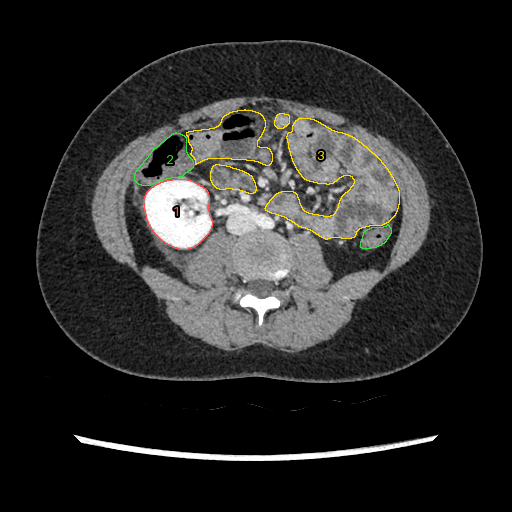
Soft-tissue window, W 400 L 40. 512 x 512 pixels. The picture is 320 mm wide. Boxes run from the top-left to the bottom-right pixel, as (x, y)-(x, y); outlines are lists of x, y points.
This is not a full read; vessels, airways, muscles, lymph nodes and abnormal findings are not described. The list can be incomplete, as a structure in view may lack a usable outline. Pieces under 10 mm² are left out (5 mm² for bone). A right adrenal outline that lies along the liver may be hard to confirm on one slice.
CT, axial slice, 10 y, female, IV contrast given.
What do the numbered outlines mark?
1: right kidney
2: large bowel
3: small bowel
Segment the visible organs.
Large bowel: outline (175, 132) (186, 137) (186, 151) (193, 161) (193, 167) (182, 176) (163, 179) (150, 185) (138, 184) (134, 180) (134, 173) (137, 168) (154, 148); (360, 224)-(391, 248)
Right kidney: outline (172, 179) (191, 180) (205, 188) (209, 195) (208, 210) (212, 220) (211, 229) (197, 245) (188, 249) (178, 249) (162, 241) (153, 232) (146, 219) (143, 203) (146, 192) (154, 185)
Small bowel: outline (244, 109) (258, 112) (263, 116) (265, 127) (257, 145) (270, 149) (272, 153) (271, 163) (265, 165) (245, 159) (208, 158) (195, 164) (195, 160) (190, 154) (192, 148) (186, 132) (213, 128) (220, 123) (224, 115); (210, 164)-(256, 193); outline (298, 118) (314, 119) (332, 130) (354, 137) (381, 160) (399, 190) (397, 211) (388, 222) (362, 227) (351, 238) (325, 239) (265, 210) (276, 193) (293, 191) (305, 211) (329, 216) (354, 182) (349, 175) (329, 184) (309, 181) (301, 176) (292, 161) (286, 138); (274, 113)-(289, 128)
Bone: outline (246, 294) (250, 294) (258, 299) (264, 299) (273, 296) (280, 302) (280, 304) (275, 308) (268, 308) (264, 312) (262, 322) (260, 324) (258, 322) (259, 316) (256, 309) (251, 306) (244, 307) (239, 302); (274, 270)-(286, 277)
Body surface (skin): outline (267, 40) (316, 42) (352, 54) (395, 82) (433, 120) (457, 156) (475, 200) (482, 263) (473, 300) (457, 327) (432, 352) (404, 369) (374, 379) (342, 383) (311, 383) (268, 377) (175, 381) (139, 377) (109, 367) (83, 351) (64, 333) (40, 290) (36, 271) (38, 227) (58, 165) (93, 110) (118, 85) (144, 66) (193, 46)